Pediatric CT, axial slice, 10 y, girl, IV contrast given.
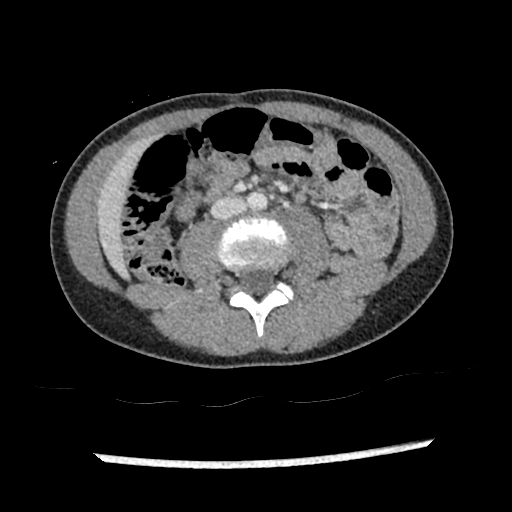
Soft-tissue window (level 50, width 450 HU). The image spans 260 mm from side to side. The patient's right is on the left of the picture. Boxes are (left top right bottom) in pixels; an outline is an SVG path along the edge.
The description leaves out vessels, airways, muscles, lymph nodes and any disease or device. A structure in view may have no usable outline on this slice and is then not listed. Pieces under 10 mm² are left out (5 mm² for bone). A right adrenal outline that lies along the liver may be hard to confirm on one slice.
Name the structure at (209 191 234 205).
Duodenum.
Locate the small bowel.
Outline M217 152L246 160L251 170L236 180L230 187L215 193L204 205L197 206L186 188L188 164L193 159H206Z; outline M272 115L310 125L317 145H326L335 137L353 138L368 150L374 165L387 169L399 203L397 232L388 255L365 262L352 251L333 249L326 235L324 215L341 210L344 206L340 200L335 196L330 199L313 198L292 179L266 171L255 163L254 152Z.
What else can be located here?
- Liver: outline M148 136H155V138L144 148L137 159L125 187L121 204L120 237L128 275V278L125 279L110 264L102 247L98 231V201L104 181L117 160L133 143Z
- Large bowel: outline M237 105L254 107L267 115L253 152L248 157H241L216 150L206 157L190 158L183 186L193 202V217L184 222L173 216L166 220L176 243L175 258L187 278L186 287L182 289L136 278L128 267L124 250L122 214L128 183L138 161L146 149L164 134H180L206 117Z; (314 129 330 143); outline M334 253L352 256L357 260L359 264L353 269L340 273H335L330 269L329 265V257L331 254Z
- Bone: outline M253 218H264L275 221L283 230L285 234V241L277 244L273 240L264 241L257 237L247 241H237L231 247L230 253L233 256L237 255L246 263L242 265L237 263H233L231 265L225 264L219 255L223 234L235 222Z; outline M280 283L286 285L291 290L292 296L286 303L274 306L268 312L263 322V332L261 335H259L252 315L244 307L232 305L230 303V299L234 294L238 292H243L255 302L260 303L276 289L278 284Z
- Body surface (skin): outline M262 89L314 92L357 105L390 123L421 151L443 185L453 227L449 260L433 292L413 315L380 339L336 357L296 365L235 368L184 365L131 351L93 331L67 300L56 275L50 247L54 203L75 159L104 129L151 104L189 94H236Z